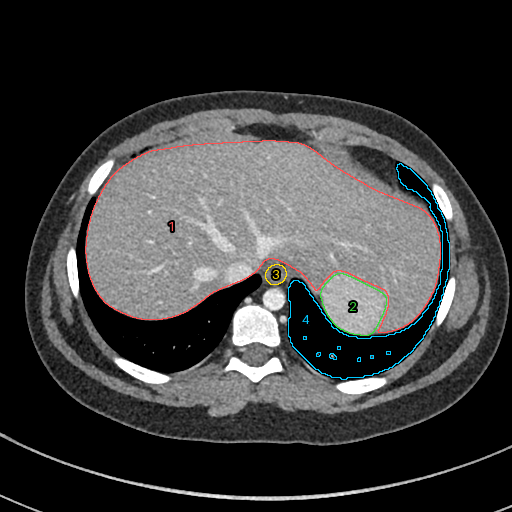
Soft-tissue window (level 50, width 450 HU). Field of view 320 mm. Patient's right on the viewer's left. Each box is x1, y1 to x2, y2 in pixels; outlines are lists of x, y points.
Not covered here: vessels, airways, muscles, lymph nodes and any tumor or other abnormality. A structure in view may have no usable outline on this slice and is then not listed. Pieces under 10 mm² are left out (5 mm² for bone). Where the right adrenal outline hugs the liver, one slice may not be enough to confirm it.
Axial CT image, girl aged 10, contrast given.
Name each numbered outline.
1: liver
2: spleen
3: esophagus
4: left lung
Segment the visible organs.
Spinal canal: x1=243 y1=343 x2=267 y2=366
Right lung: outline [88, 213, 83, 259, 89, 283, 108, 308, 126, 318, 141, 322, 171, 320, 197, 308, 217, 292, 254, 275, 260, 278, 259, 284, 235, 306, 217, 344, 198, 361, 176, 371, 161, 371, 141, 365, 120, 354, 102, 336, 84, 304, 77, 248]; 29.7 cm²
Left lung: outline [399, 163, 410, 168, 427, 185, 444, 218, 449, 242, 449, 269, 443, 294, 423, 338, 398, 363, 363, 377, 331, 377, 315, 369, 290, 342, 288, 287, 293, 280, 305, 285, 334, 328, 358, 338, 393, 334, 413, 324, 432, 301, 440, 283, 440, 226, 430, 204, 400, 182, 396, 169]; 31.2 cm²
Esophagus: x1=265 y1=264 x2=286 y2=284; 1.4 cm²
Liver: outline [262, 140, 304, 144, 368, 186, 417, 206, 430, 216, 440, 242, 438, 274, 431, 296, 411, 322, 392, 331, 378, 332, 388, 306, 388, 296, 383, 289, 337, 270, 315, 290, 299, 271, 273, 258, 265, 260, 248, 277, 214, 291, 187, 311, 172, 317, 136, 318, 103, 301, 88, 273, 85, 246, 92, 210, 110, 177, 132, 159, 151, 150]; 179.0 cm²
Spleen: outline [337, 273, 351, 276, 385, 295, 385, 309, 372, 333, 368, 335, 349, 333, 337, 327, 327, 315, 320, 292, 324, 284]; 11.7 cm²
Bones: x1=67 y1=249 x2=78 y2=295; outline [110, 160, 112, 161, 112, 165, 109, 172, 97, 189, 93, 193, 91, 193, 88, 190, 88, 186, 92, 176, 99, 167]; outline [116, 359, 122, 359, 131, 362, 148, 370, 167, 376, 168, 379, 167, 381, 162, 383, 149, 383, 143, 381, 121, 368, 116, 363]; outline [274, 357, 278, 359, 282, 368, 281, 370, 266, 374, 255, 382, 235, 369, 226, 369, 232, 358, 236, 358, 248, 366, 260, 367]; x1=232 y1=305 x2=279 y2=346; x1=337 y1=378 x2=385 y2=394; outline [434, 185, 439, 186, 444, 191, 450, 202, 452, 208, 452, 215, 450, 218, 447, 218, 445, 216, 436, 199, 433, 189]; outline [452, 278, 455, 283, 454, 295, 447, 313, 439, 324, 437, 322, 438, 311, 446, 287]
Skin surface: outline [227, 90, 331, 96, 393, 112, 426, 134, 472, 190, 493, 225, 510, 266, 510, 314, 491, 361, 470, 389, 448, 408, 411, 427, 337, 445, 187, 441, 151, 435, 89, 409, 63, 389, 48, 371, 28, 328, 24, 285, 36, 230, 58, 185, 86, 148, 124, 117, 163, 100]